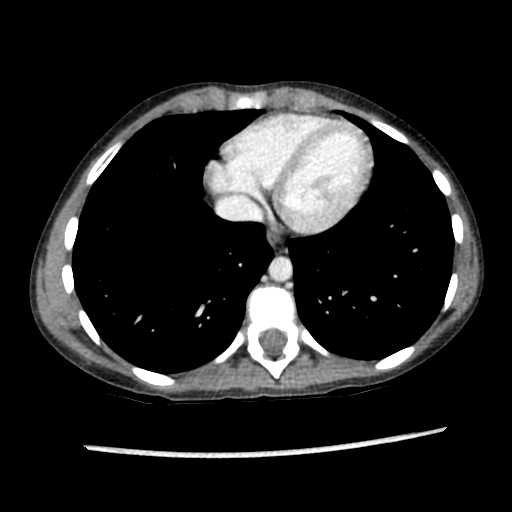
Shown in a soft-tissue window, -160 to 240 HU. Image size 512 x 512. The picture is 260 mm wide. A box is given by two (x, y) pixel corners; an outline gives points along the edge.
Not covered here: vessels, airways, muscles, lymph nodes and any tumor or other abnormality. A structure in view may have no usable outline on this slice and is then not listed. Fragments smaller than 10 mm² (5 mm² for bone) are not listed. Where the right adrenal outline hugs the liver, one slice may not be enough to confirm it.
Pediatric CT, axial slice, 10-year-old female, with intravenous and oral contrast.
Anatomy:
- Right lung: outline (235, 110) (257, 110) (259, 114) (223, 140) (207, 159) (201, 174) (201, 199) (222, 220) (260, 224) (273, 255) (245, 298) (243, 317) (235, 335) (220, 353) (181, 371) (146, 369) (127, 360) (100, 336) (78, 296) (72, 258) (80, 216) (94, 183) (122, 147) (147, 124) (177, 114) with a hole (147, 246) (154, 252) (145, 258) (141, 252) with a hole (208, 299) (211, 301) (203, 314) (194, 318) (197, 307)
- Heart: outline (288, 111) (324, 113) (343, 118) (360, 129) (371, 145) (371, 175) (357, 202) (335, 223) (309, 234) (292, 233) (271, 226) (268, 212) (258, 199) (233, 192) (219, 148) (260, 116)
- Spinal canal: (260, 329)-(285, 354)
- Esophagus: (267, 232)-(285, 251)
- Left lung: outline (349, 116) (363, 120) (413, 152) (445, 200) (453, 235) (451, 273) (436, 316) (411, 344) (375, 359) (341, 355) (315, 339) (298, 313) (294, 265) (288, 249) (290, 240) (315, 236) (338, 224) (362, 202) (370, 187) (376, 164) (372, 142)
- Skeleton: (62, 266)-(73, 292); (64, 218)-(77, 248); (80, 312)-(98, 342); outline (117, 144) (119, 146) (114, 155) (98, 176) (93, 181) (89, 182) (88, 174) (92, 167) (108, 150); outline (136, 368) (166, 376) (172, 382) (167, 385) (157, 385) (150, 383) (136, 375) (134, 372); outline (238, 334) (242, 335) (242, 342) (224, 360) (219, 361) (217, 358) (232, 344); (238, 98)-(251, 107); outline (265, 287) (281, 288) (289, 294) (293, 305) (291, 322) (298, 330) (296, 340) (298, 350) (277, 377) (255, 359) (248, 350) (247, 332) (252, 322) (249, 311) (250, 298) (255, 290) with a hole (269, 327) (277, 327) (285, 331) (288, 337) (284, 348) (286, 356) (275, 362) (262, 357) (263, 351) (257, 340) (258, 334); (301, 331)-(325, 353); (374, 122)-(406, 141); (377, 348)-(412, 369); (434, 171)-(450, 193); (445, 275)-(457, 307); (452, 215)-(462, 241)
- Outer skin contour: outline (287, 80) (337, 86) (375, 103) (416, 130) (446, 161) (473, 211) (483, 254) (481, 293) (463, 327) (435, 354) (397, 377) (300, 399) (177, 403) (112, 386) (64, 358) (45, 339) (34, 320) (29, 298) (30, 271) (46, 221) (65, 184) (89, 149) (131, 109) (169, 88) (197, 82) (261, 84)